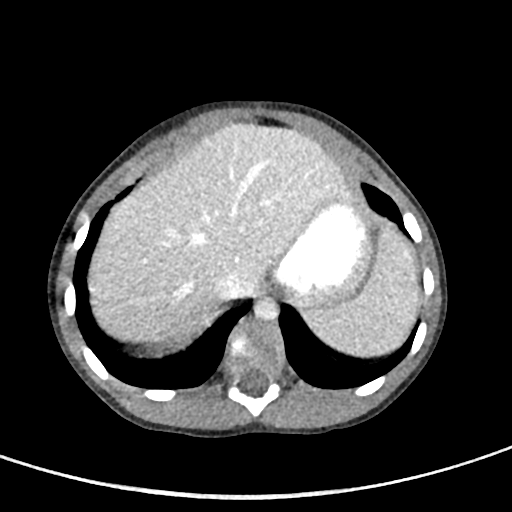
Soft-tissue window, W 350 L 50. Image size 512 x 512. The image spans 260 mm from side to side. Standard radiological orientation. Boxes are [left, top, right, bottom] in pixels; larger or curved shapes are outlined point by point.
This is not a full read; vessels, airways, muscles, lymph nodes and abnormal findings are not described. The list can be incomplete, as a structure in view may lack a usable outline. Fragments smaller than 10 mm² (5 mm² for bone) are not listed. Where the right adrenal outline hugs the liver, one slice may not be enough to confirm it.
Axial CT, boy aged 4, with contrast.
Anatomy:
Spinal canal: [240, 368, 269, 397]
Right lung: outline 106,206 85,270 85,289 90,320 115,354 140,361 164,360 187,354 228,313 244,309 227,334 217,365 200,383 189,387 144,387 128,383 107,369 84,337 76,315 76,260 93,220
Left lung: outline 282,315 292,322 318,353 344,366 369,368 392,357 408,342 408,349 391,368 364,383 347,387 323,387 307,381 290,362 280,325; outline 366,186 378,190 391,200 395,205 401,218 400,223 376,210 371,205 364,190
Liver: outline 231,124 279,127 312,137 342,167 355,195 350,200 335,198 325,201 314,210 269,267 268,287 263,294 232,299 168,345 137,348 118,341 99,325 89,292 92,258 110,210 164,163 205,134
Spleen: outline 382,224 394,228 412,246 419,269 421,302 413,325 400,345 375,356 353,355 320,338 298,308 331,306 358,292 370,272 378,227
Stomach: outline 335,200 351,202 369,217 375,236 371,265 361,286 350,296 321,306 297,304 281,292 269,272 316,210
Skeleton: [65, 284, 75, 315]; [73, 218, 88, 249]; [83, 348, 108, 379]; [145, 390, 174, 401]; outline 272,384 277,385 279,388 277,392 278,394 275,398 268,402 257,415 254,415 243,404 233,400 229,396 231,388 234,387 240,393 248,397 254,399 261,398 264,396 268,388; [232, 339, 244, 352]; [356, 377, 384, 395]; [404, 213, 421, 242]; [412, 323, 426, 353]; [423, 268, 434, 294]
Outer skin contour: outline 219,100 286,101 332,116 357,133 382,157 417,200 433,226 443,256 447,287 441,333 426,363 405,390 382,411 361,423 318,434 227,438 191,437 149,430 125,419 99,398 77,374 60,347 48,308 48,272 56,241 76,202 104,168 142,133 178,112